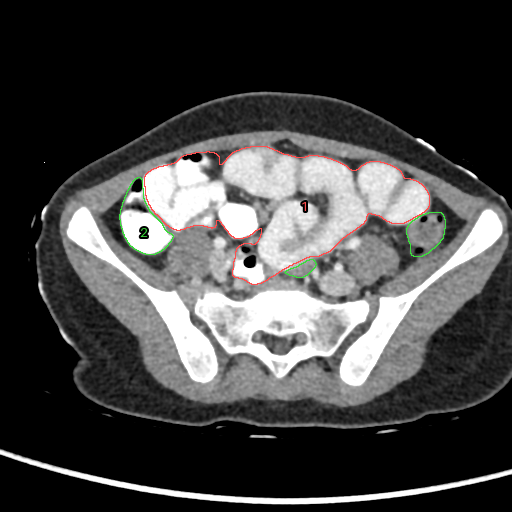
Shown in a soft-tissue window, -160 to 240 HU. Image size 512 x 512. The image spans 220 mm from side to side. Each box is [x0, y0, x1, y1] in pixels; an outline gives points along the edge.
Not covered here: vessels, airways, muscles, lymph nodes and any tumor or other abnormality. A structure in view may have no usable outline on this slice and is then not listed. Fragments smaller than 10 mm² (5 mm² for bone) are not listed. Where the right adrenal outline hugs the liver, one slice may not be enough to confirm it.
Transverse CT slice, girl, 6 years old, contrast given.
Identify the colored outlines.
1: small intestine
2: large intestine
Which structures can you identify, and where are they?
| Organ or tissue | Where |
|---|---|
| Large intestine | outline 137,177 142,179 143,197 149,210 162,223 164,228 173,235 168,245 155,254 145,254 130,246 124,237 120,225 119,214 122,202 130,184; [284, 259, 316, 277]; [406, 212, 445, 256]; 7.5 cm² |
| Small intestine | outline 250,146 267,146 296,157 324,156 352,170 369,161 390,164 405,178 416,180 425,187 429,206 404,223 391,223 369,213 363,224 330,251 307,257 261,283 251,284 232,275 233,261 239,245 254,244 258,240 260,228 243,238 231,236 218,220 212,228 194,225 173,229 151,209 144,186 144,176 148,171 173,163 183,155 214,152 221,164 232,152; 41.9 cm² |
| Bones | outline 81,207 89,211 101,236 126,267 153,288 174,291 178,295 189,313 190,322 207,338 213,348 217,370 209,381 196,381 190,376 166,323 146,293 117,267 68,236 69,223; outline 267,290 297,290 325,304 363,300 368,304 368,311 365,319 347,333 331,354 300,359 285,374 277,377 256,355 228,352 195,311 198,298 202,299 207,292 218,292 230,300 243,302 with a hole 258,329 281,335 303,331 307,337 303,344 287,354 275,355 250,340; outline 488,209 497,215 501,223 500,235 484,250 444,272 421,291 393,331 364,381 359,385 346,383 340,376 342,359 353,343 370,328 378,314 380,298 396,297 421,285 458,250 481,214 |
| Skin surface | outline 256,91 318,94 358,105 424,140 510,199 510,386 477,405 453,413 390,426 346,430 165,423 107,409 80,391 72,354 41,298 36,279 35,246 46,204 57,189 81,168 172,116 215,98 |